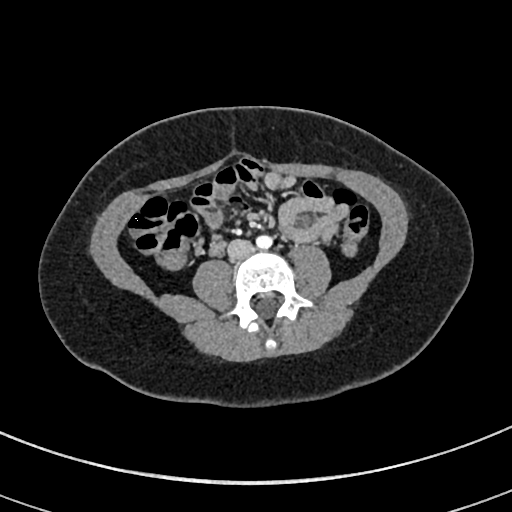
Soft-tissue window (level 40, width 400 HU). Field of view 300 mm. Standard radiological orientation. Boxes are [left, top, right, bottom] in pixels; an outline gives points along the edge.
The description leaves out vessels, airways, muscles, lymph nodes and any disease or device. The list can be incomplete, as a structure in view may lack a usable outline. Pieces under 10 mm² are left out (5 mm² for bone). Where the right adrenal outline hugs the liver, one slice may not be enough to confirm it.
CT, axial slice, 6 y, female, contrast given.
Structures:
| Label | Position |
|---|---|
| Small bowel | outline 242,156 250,158 278,174 294,175 296,182 291,187 273,191 260,177 257,191 254,191 239,181 234,192 240,194 252,209 245,211 235,203 228,204 217,198 215,201 223,215 223,222 219,228 211,229 191,207 189,198 198,183 212,180 217,171 237,162; outline 306,178 317,183 327,196 331,196 336,205 345,204 347,206 346,215 339,222 338,232 327,246 320,237 313,243 296,243 285,237 278,227 279,206 290,198 302,194 300,187 |
| Large bowel | outline 155,194 164,195 171,200 185,201 189,210 199,219 199,233 190,243 186,262 178,270 162,269 152,255 140,253 134,247 128,231 127,222 131,215 148,197; outline 337,186 342,186 352,190 357,195 358,200 369,207 368,231 365,237 358,244 357,254 353,257 346,256 341,250 341,240 348,214 348,206 345,203 336,204 334,202 332,191 |
| Bone | outline 260,253 273,254 285,262 292,273 295,292 309,301 311,305 301,305 292,320 283,315 279,317 277,312 285,301 285,296 276,289 257,291 249,298 249,306 257,315 251,321 257,325 257,329 249,331 247,327 243,328 240,325 240,317 231,312 238,302 236,276 242,263; [266, 340, 275, 346] |
| Body surface (skin) | outline 225,106 284,106 333,116 369,132 406,155 437,177 457,198 471,231 471,275 462,296 437,334 405,366 374,383 326,399 238,409 167,401 144,395 84,364 62,343 42,306 38,267 46,238 80,180 105,153 139,129 177,114 |